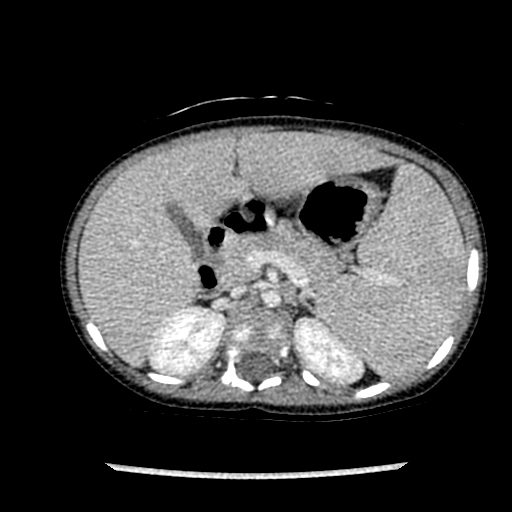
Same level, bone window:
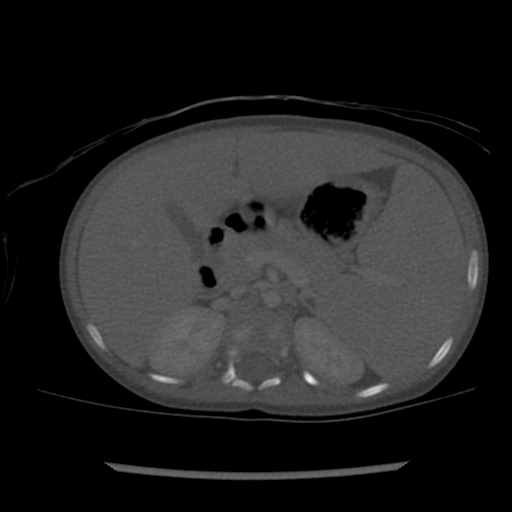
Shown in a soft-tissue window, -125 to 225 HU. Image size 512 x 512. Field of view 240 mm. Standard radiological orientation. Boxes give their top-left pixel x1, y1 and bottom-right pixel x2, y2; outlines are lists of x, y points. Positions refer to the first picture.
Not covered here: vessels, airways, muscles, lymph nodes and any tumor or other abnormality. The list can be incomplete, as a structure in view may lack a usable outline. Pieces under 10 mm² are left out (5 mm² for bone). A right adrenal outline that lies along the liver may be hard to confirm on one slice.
CT, axial slice, 2-year-old boy, IV contrast given.
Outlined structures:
Spinal canal: x1=238 y1=353 x2=273 y2=380
Liver: outline [266, 131, 333, 136, 363, 144, 398, 160, 382, 167, 327, 175, 278, 196, 244, 194, 205, 224, 200, 223, 179, 200, 164, 200, 160, 213, 189, 258, 194, 300, 189, 305, 167, 312, 151, 330, 144, 362, 138, 366, 130, 364, 106, 341, 82, 296, 79, 253, 96, 203, 114, 180, 150, 156, 204, 140]
Gallbladder: outline [169, 201, 178, 203, 197, 224, 204, 240, 205, 255, 203, 257, 195, 258, 192, 256, 177, 229, 164, 215, 162, 207, 165, 203]
Spleen: outline [403, 162, 414, 164, 428, 173, 449, 200, 461, 233, 465, 271, 459, 309, 445, 338, 414, 371, 388, 379, 318, 315, 314, 301, 330, 280, 355, 272, 360, 267, 357, 256, 360, 243, 385, 209, 396, 168]
Stomach: x1=243 y1=197 x2=274 y2=231; outline [340, 176, 359, 178, 375, 184, 380, 191, 381, 202, 357, 241, 349, 249, 336, 252, 322, 247, 306, 236, 296, 225, 295, 219, 305, 193, 313, 184, 324, 178]
Pancreas: outline [278, 230, 298, 233, 341, 260, 344, 269, 321, 285, 313, 287, 305, 269, 288, 256, 273, 250, 255, 249, 246, 255, 250, 277, 241, 283, 226, 285, 221, 261, 227, 247, 234, 240, 252, 238]
Duodenum: outline [238, 206, 243, 209, 255, 232, 251, 235, 229, 234, 226, 237, 219, 258, 224, 289, 213, 298, 203, 298, 199, 295, 196, 288, 194, 264, 202, 260, 208, 253, 206, 231, 216, 217]
Small intestine: x1=277 y1=217 x2=292 y2=228
Right kidney: outline [191, 306, 209, 308, 224, 316, 224, 330, 215, 352, 202, 368, 189, 375, 165, 374, 154, 370, 148, 357, 154, 330, 173, 312]
Left kidney: outline [301, 317, 312, 317, 320, 321, 362, 361, 364, 372, 357, 381, 349, 384, 334, 383, 315, 374, 300, 361, 293, 344, 293, 330, 295, 322]
Skeleton: x1=87 y1=323 x2=105 y2=349; x1=150 y1=373 x2=179 y2=384; x1=222 y1=362 x2=252 y2=390; x1=259 y1=376 x2=280 y2=389; x1=303 y1=371 x2=318 y2=385; x1=356 y1=383 x2=388 y2=397; x1=427 y1=337 x2=452 y2=367; x1=467 y1=250 x2=478 y2=289
Outer skin contour: outline [252, 114, 334, 118, 392, 130, 437, 153, 469, 189, 485, 233, 485, 294, 479, 318, 461, 355, 445, 376, 425, 393, 392, 405, 337, 415, 180, 409, 152, 402, 122, 385, 95, 361, 79, 339, 64, 304, 60, 254, 68, 220, 87, 186, 113, 160, 153, 137, 198, 122]